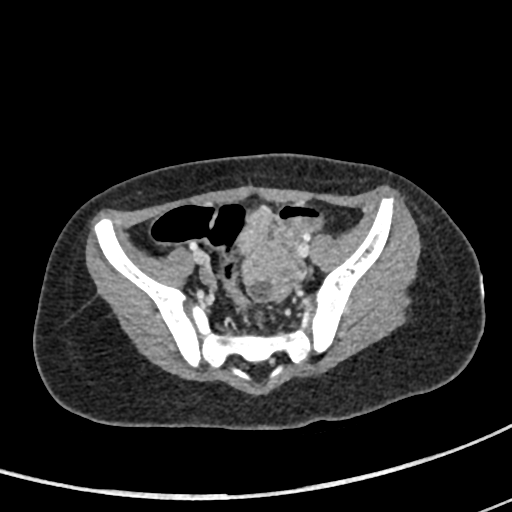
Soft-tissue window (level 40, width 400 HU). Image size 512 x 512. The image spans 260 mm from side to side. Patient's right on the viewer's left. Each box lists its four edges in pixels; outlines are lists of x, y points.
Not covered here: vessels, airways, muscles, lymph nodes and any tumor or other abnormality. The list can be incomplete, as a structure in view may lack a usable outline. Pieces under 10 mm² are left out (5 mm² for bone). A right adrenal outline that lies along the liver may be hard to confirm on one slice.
Axial CT image, girl aged 4, with contrast.
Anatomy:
Small intestine: outline (286, 205) (317, 208) (323, 224) (319, 231) (307, 231) (296, 246) (297, 255) (305, 263) (302, 283) (281, 301) (255, 304) (240, 282) (235, 247) (246, 228) (249, 207) (257, 207) (275, 215)
Large intestine: outline (231, 202) (241, 204) (246, 211) (243, 230) (233, 246) (238, 282) (249, 300) (244, 313) (226, 289) (220, 270) (221, 257) (216, 250) (198, 240) (171, 245) (159, 243) (150, 236) (154, 221) (174, 206) (187, 203) (218, 206)
Rectum: left=254, top=310, right=264, bottom=323
Bones: outline (103, 219) (111, 222) (123, 252) (142, 273) (158, 283) (175, 288) (184, 296) (182, 308) (195, 332) (198, 343) (200, 358) (195, 366) (190, 364) (181, 353) (152, 298) (117, 270) (105, 256) (95, 230) (96, 224); outline (196, 306) (205, 315) (209, 332) (215, 336) (221, 338) (227, 336) (231, 338) (251, 336) (274, 338) (301, 331) (309, 342) (309, 349) (305, 356) (297, 362) (291, 358) (284, 348) (277, 349) (266, 358) (258, 360) (250, 360) (240, 353) (231, 352) (225, 356) (218, 366) (214, 366) (204, 357) (202, 352) (207, 335) (200, 331) (194, 318) (193, 309); left=234, top=370, right=247, bottom=378; left=272, top=368, right=280, bottom=375; left=303, top=314, right=307, bottom=325; outline (384, 198) (393, 200) (391, 221) (385, 243) (377, 258) (352, 287) (330, 344) (319, 352) (314, 348) (312, 329) (318, 307) (318, 292) (326, 277) (362, 244)
Skin surface: outline (262, 153) (308, 154) (378, 166) (408, 179) (444, 209) (472, 247) (483, 280) (483, 332) (467, 365) (455, 378) (433, 391) (359, 417) (295, 429) (114, 427) (90, 421) (63, 407) (42, 381) (34, 357) (33, 333) (48, 259) (70, 218) (94, 196) (134, 176) (185, 162)